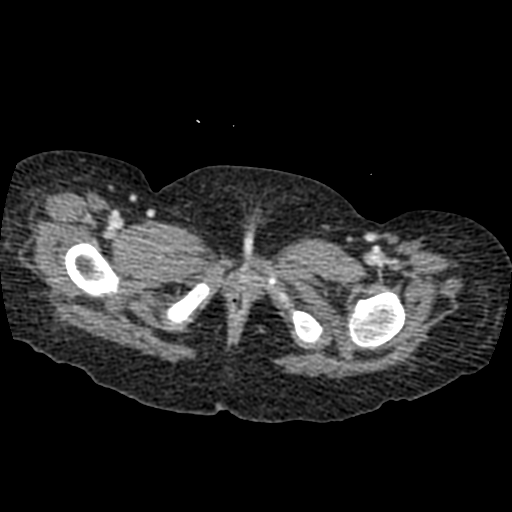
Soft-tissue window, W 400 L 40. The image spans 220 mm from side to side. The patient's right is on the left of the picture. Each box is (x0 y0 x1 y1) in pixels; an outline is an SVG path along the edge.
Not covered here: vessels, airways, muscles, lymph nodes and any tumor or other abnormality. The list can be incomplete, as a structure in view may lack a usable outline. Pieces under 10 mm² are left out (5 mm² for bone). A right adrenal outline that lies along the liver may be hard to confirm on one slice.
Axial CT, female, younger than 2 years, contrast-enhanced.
Structures:
| Structure | Location |
|---|---|
| Right proximal femur | (66 243 118 295); about 3.4 cm² on this slice |
| Rectum | (230 292 245 315) |
| Left proximal femur | (349 292 404 346); about 4.2 cm² on this slice |
| Other bones | outline M199 284H205L209 289L208 293L187 317L180 322H175L169 318V309L174 304L183 299Z; (293 311 321 341) |
| Outer skin contour | outline M54 150L92 152L116 158L159 184L215 165L270 168L319 181L372 218L384 219L416 210L444 211L469 218L487 229L510 251L507 299L510 303L492 351L478 369L433 392L388 403L354 417L327 422H258L226 414L179 413L146 405L109 389L81 371L24 343L14 332L1 304L4 300L0 271L1 207L18 167L35 154Z |